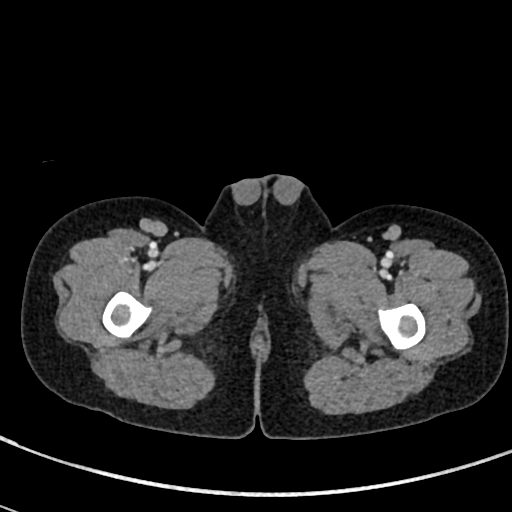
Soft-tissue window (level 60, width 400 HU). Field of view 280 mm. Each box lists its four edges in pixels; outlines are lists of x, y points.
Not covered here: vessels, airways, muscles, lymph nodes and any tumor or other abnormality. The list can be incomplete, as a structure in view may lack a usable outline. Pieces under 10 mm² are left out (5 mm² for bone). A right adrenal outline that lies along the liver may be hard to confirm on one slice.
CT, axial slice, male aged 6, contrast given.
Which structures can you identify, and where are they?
| Label | Position |
|---|---|
| Gonads (testes) | outline (250, 180) (256, 180) (260, 185) (260, 194) (258, 198) (254, 202) (246, 205) (237, 203) (232, 194) (233, 188) (241, 182); outline (280, 177) (294, 179) (301, 186) (301, 191) (298, 197) (291, 204) (281, 203) (274, 195) (273, 184) |
| Bones | outline (121, 291) (128, 293) (143, 306) (151, 309) (144, 321) (127, 337) (119, 337) (114, 335) (106, 328) (102, 320) (104, 310) (109, 301); outline (410, 303) (416, 306) (423, 316) (425, 331) (422, 338) (417, 343) (408, 348) (400, 349) (393, 345) (383, 330) (378, 311) (381, 309) (393, 309) |
| Skin surface | outline (270, 174) (286, 175) (302, 182) (327, 214) (337, 220) (376, 206) (420, 206) (463, 221) (488, 242) (510, 285) (510, 351) (497, 380) (479, 401) (416, 425) (353, 437) (281, 440) (252, 434) (237, 439) (212, 439) (123, 423) (61, 399) (39, 380) (28, 363) (22, 344) (22, 296) (32, 254) (45, 232) (57, 220) (85, 204) (124, 196) (156, 198) (193, 216) (201, 216) (230, 184) |